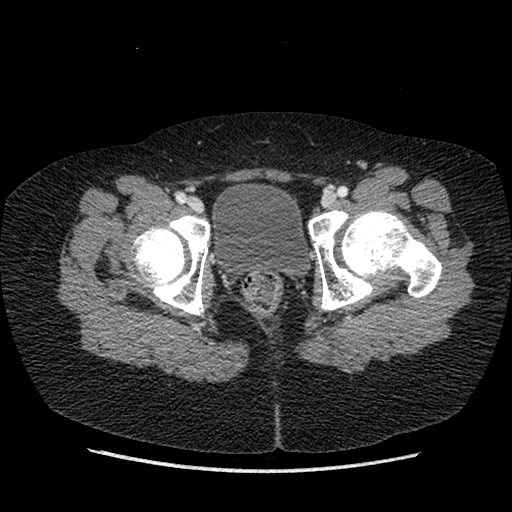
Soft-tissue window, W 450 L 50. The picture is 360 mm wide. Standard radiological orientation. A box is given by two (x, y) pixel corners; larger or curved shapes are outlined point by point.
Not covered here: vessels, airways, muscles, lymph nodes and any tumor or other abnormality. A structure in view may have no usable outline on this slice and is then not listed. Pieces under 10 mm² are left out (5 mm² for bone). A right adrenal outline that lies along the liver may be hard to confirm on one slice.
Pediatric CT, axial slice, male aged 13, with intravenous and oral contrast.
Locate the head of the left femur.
Outline (371, 212) (383, 212) (398, 219) (409, 235) (437, 260) (440, 266) (439, 274) (428, 292) (420, 296) (411, 295) (408, 291) (411, 277) (400, 265) (393, 265) (376, 275) (365, 276) (348, 264) (343, 251) (344, 236) (357, 218).
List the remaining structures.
Head of the right femur: (131, 228)-(183, 282)
Bladder: outline (245, 183) (279, 188) (295, 201) (309, 259) (309, 267) (304, 273) (292, 274) (263, 266) (231, 273) (218, 264) (213, 207) (225, 189)
Rectum: (241, 269)-(282, 317)
Remaining bones: outline (181, 217) (203, 219) (209, 225) (209, 236) (206, 242) (207, 253) (201, 286) (203, 310) (199, 314) (189, 313) (162, 301) (153, 292) (155, 283) (168, 282) (170, 284) (190, 270) (192, 258) (188, 241) (169, 225) (170, 222); outline (333, 210) (342, 211) (348, 216) (333, 234) (332, 253) (334, 261) (338, 267) (367, 282) (372, 289) (369, 294) (352, 303) (334, 309) (324, 309) (321, 299) (320, 265) (314, 247) (315, 241) (309, 232) (308, 224) (313, 218)
Body surface (skin): outline (244, 112) (305, 112) (337, 116) (390, 134) (457, 144) (480, 154) (492, 164) (510, 217) (510, 294) (487, 363) (472, 391) (453, 415) (412, 433) (338, 453) (304, 455) (278, 451) (247, 456) (207, 455) (140, 443) (93, 429) (59, 414) (43, 397) (20, 354) (1, 294) (1, 217) (11, 193) (30, 176) (65, 157) (107, 146) (133, 144) (163, 128) (189, 120)